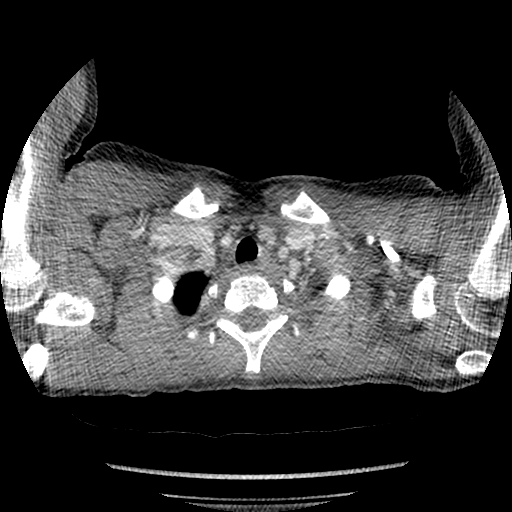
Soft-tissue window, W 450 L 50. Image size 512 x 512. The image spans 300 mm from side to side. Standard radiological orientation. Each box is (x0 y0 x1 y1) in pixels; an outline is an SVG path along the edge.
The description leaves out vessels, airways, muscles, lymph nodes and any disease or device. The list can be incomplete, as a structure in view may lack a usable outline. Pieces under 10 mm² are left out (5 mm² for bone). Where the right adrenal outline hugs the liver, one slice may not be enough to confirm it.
Axial CT image, male aged 12, with intravenous and oral contrast.
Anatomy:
| Label | Position |
|---|---|
| Spinal canal | (237 306 266 332) |
| Right lung | (174 274 203 313) |
| Esophagus | (248 260 268 270) |
| Bones | outline M30 137L28 143L34 153L30 155L36 165L32 177L35 182L31 184L32 192L29 193L31 197L28 199L29 207L25 220V232L28 234L26 251L39 264L38 270L45 278H40L43 287L32 304L17 311H8L4 303L1 271V258L5 246L4 211L12 177Z; (23 343 50 377); (36 292 94 326); (152 274 173 303); outline M195 188H199L203 194L204 203L206 205L208 206L210 204H215L217 208L214 211L206 215H203L197 219L186 217L174 211L173 210L175 206Z; (208 284 217 296); outline M280 314L286 315L287 319L282 326L271 336L264 347L260 358L259 370L257 372L247 371V356L243 346L235 338L219 327L217 322L221 318L229 320L236 324L243 332L248 333L259 331L266 325L267 321L274 319V317L277 318Z; (224 275 277 312); outline M301 192H303L322 210L326 217L324 221L310 222L303 217L299 221H296L291 219L282 211V207L285 204H292Z; (284 281 293 291); (325 274 349 300); (412 275 436 318); outline M503 197L511 239L507 305L497 336L485 337L479 332L476 333L462 320L456 309L454 288L472 271L471 266L477 258L476 254L480 253L487 239Z; (456 350 488 373) |
| Skin surface | outline M84 69L93 71L97 83V112L91 131L92 140L124 142L166 158L210 166L244 179L303 174L338 180H365L416 174L451 188L460 181L461 172L448 113L454 104L463 108L485 143L510 208V299L481 375L472 384L448 392H429L389 384L319 389H222L144 396L55 397L41 391L22 360L1 299V208L32 131L61 90Z |